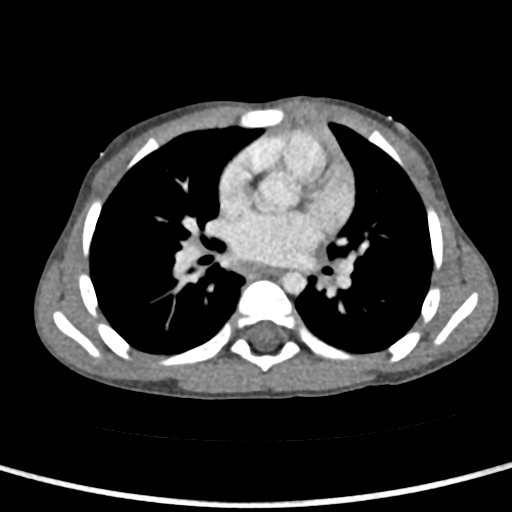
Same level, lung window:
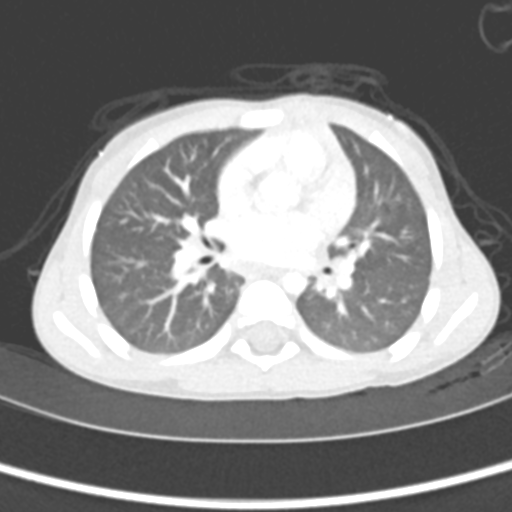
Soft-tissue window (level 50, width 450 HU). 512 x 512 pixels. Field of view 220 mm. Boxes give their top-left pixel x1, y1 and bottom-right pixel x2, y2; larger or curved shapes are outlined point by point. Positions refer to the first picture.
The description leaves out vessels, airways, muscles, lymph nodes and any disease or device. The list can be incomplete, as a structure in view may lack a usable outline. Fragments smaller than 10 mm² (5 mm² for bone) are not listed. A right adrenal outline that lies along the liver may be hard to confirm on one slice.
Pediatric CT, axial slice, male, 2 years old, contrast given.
On this slice:
| Organ or tissue | Where |
|---|---|
| Spinal canal | outline [261, 322, 268, 322, 274, 325, 279, 331, 278, 343, 273, 348, 268, 350, 258, 349, 254, 346, 250, 339, 251, 328] |
| Right lung | outline [233, 127, 256, 130, 258, 134, 240, 147, 222, 167, 217, 180, 216, 215, 203, 223, 188, 214, 180, 220, 188, 235, 179, 241, 181, 247, 173, 254, 170, 275, 175, 284, 169, 292, 175, 296, 187, 284, 196, 284, 217, 267, 243, 279, 235, 307, 219, 329, 198, 345, 175, 353, 152, 353, 139, 349, 112, 326, 100, 307, 92, 282, 90, 250, 102, 208, 136, 164, 173, 139, 191, 132]; x1=204 y1=239 x2=222 y2=249 |
| Left lung | outline [335, 124, 351, 130, 378, 148, 403, 171, 419, 197, 427, 221, 431, 271, 419, 312, 399, 338, 374, 351, 353, 351, 326, 341, 306, 324, 296, 307, 298, 297, 310, 286, 333, 301, 336, 311, 346, 316, 344, 296, 352, 287, 356, 261, 370, 247, 372, 236, 389, 238, 385, 233, 374, 233, 377, 221, 359, 230, 356, 236, 343, 231, 356, 207, 356, 175, 332, 130]; x1=328 y1=247 x2=346 y2=257 |
| Heart | outline [285, 132, 306, 133, 332, 151, 345, 166, 353, 193, 353, 204, 342, 224, 309, 262, 296, 268, 266, 264, 241, 255, 226, 237, 221, 219, 221, 181, 226, 169, 255, 141] |
| Thymus | outline [291, 120, 306, 120, 323, 124, 331, 133, 345, 158, 351, 170, 353, 181, 352, 176, 343, 160, 327, 144, 314, 135, 302, 130, 286, 130, 264, 135, 270, 127] |
| Esophagus | x1=249 y1=263 x2=280 y2=278 |
| Skeleton | outline [55, 312, 60, 312, 81, 334, 88, 339, 98, 351, 99, 355, 92, 355, 75, 339, 64, 333, 58, 327, 54, 320, 53, 316]; x1=79 y1=275 x2=96 y2=315; x1=83 y1=202 x2=100 y2=254; x1=98 y1=324 x2=128 y2=358; outline [150, 139, 153, 139, 156, 142, 157, 147, 146, 153, 130, 165, 135, 155]; outline [227, 324, 230, 327, 229, 336, 226, 342, 211, 357, 190, 363, 188, 362, 168, 365, 163, 363, 165, 360, 183, 354, 210, 341, 219, 334]; outline [241, 339, 247, 344, 249, 352, 256, 357, 277, 356, 288, 342, 292, 342, 295, 344, 298, 350, 290, 357, 274, 363, 264, 370, 256, 363, 246, 359, 239, 353, 232, 350, 233, 345, 238, 340]; outline [258, 281, 271, 282, 278, 286, 283, 292, 291, 306, 291, 311, 287, 315, 293, 318, 293, 325, 291, 327, 278, 324, 271, 319, 260, 319, 242, 326, 238, 324, 238, 321, 241, 318, 247, 317, 239, 310, 242, 296, 251, 284]; outline [264, 110, 279, 110, 282, 113, 282, 117, 277, 123, 273, 125, 249, 126, 244, 125, 242, 123, 242, 117, 247, 113, 252, 111]; outline [302, 328, 318, 341, 346, 354, 349, 357, 343, 359, 331, 358, 315, 352, 303, 340, 300, 332]; outline [375, 131, 378, 132, 394, 149, 400, 162, 379, 145, 369, 139, 369, 137]; x1=389 y1=332 x2=419 y2=361; x1=422 y1=289 x2=439 y2=321; outline [430, 211, 433, 211, 437, 216, 440, 223, 442, 236, 442, 259, 438, 267, 436, 265, 432, 250, 428, 222, 428, 213]; outline [474, 293, 477, 295, 477, 300, 473, 309, 451, 330, 443, 341, 437, 344, 435, 342, 436, 338, 446, 326, 451, 317] |
| Outer skin contour | outline [300, 95, 336, 98, 365, 106, 396, 120, 422, 143, 433, 161, 457, 220, 483, 256, 495, 281, 497, 308, 483, 338, 455, 361, 410, 381, 325, 396, 277, 399, 196, 399, 138, 392, 90, 379, 59, 361, 38, 333, 34, 317, 35, 295, 44, 266, 70, 215, 83, 180, 103, 150, 131, 126, 175, 108, 207, 101, 255, 102] |